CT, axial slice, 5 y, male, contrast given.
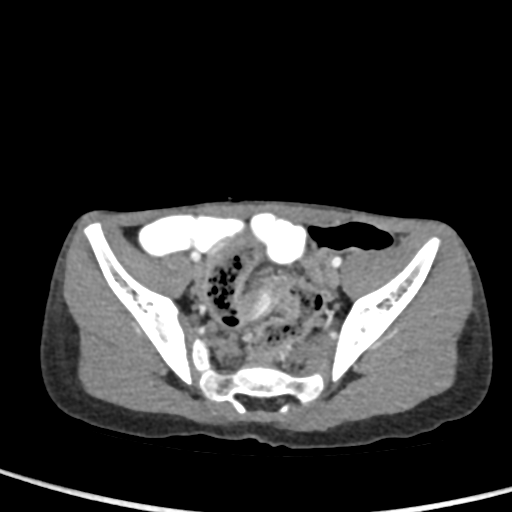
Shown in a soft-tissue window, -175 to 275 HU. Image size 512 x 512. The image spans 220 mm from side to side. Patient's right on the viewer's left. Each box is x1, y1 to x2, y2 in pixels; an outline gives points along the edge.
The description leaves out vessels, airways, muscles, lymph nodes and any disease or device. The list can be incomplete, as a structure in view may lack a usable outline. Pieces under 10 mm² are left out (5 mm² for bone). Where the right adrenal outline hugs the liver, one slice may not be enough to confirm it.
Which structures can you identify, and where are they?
[{"structure": "small intestine", "location": ["outline [264, 212, 277, 214, 304, 228, 305, 248, 298, 259, 285, 265, 275, 264, 265, 254, 261, 241, 250, 232, 209, 255, 189, 249, 154, 257, 145, 253, 138, 244, 140, 228, 164, 216, 203, 214, 247, 219]", "x1=245 y1=293 x2=272 y2=325"], "area": "11.8 cm²"},
{"structure": "large intestine", "location": ["outline [248, 234, 260, 244, 262, 257, 244, 282, 244, 294, 269, 278, 289, 275, 305, 279, 335, 296, 297, 345, 283, 357, 272, 361, 254, 359, 247, 352, 256, 328, 282, 314, 275, 308, 267, 291, 258, 298, 243, 323, 235, 328, 217, 323, 204, 301, 203, 282, 208, 262]", "outline [346, 220, 362, 220, 388, 228, 395, 237, 394, 246, 377, 252, 353, 252, 347, 254, 327, 252, 321, 260, 318, 259, 311, 251, 306, 227, 309, 224, 333, 224]"], "area": "19.9 cm²"},
{"structure": "bones", "location": ["outline [94, 223, 100, 225, 107, 244, 124, 270, 145, 288, 169, 298, 177, 309, 177, 320, 184, 336, 190, 383, 184, 381, 168, 365, 108, 284, 84, 232, 85, 228]", "outline [196, 340, 203, 343, 207, 352, 209, 369, 217, 375, 231, 377, 245, 368, 262, 367, 277, 370, 293, 378, 318, 374, 322, 379, 323, 386, 313, 399, 306, 402, 303, 402, 295, 393, 259, 396, 235, 392, 232, 398, 244, 409, 244, 412, 240, 413, 229, 400, 212, 399, 200, 386, 203, 373, 197, 369, 192, 356]", "outline [434, 237, 439, 240, 437, 250, 416, 293, 380, 336, 334, 380, 332, 370, 339, 335, 354, 303, 393, 279]"]},
{"structure": "skin surface", "location": ["outline [223, 199, 300, 201, 330, 205, 371, 217, 428, 218, 455, 231, 478, 270, 490, 320, 492, 370, 486, 393, 478, 405, 462, 417, 420, 435, 331, 449, 292, 449, 198, 436, 139, 437, 91, 425, 63, 411, 49, 395, 42, 378, 40, 336, 52, 271, 73, 224, 84, 214, 95, 210, 143, 210]"]}]